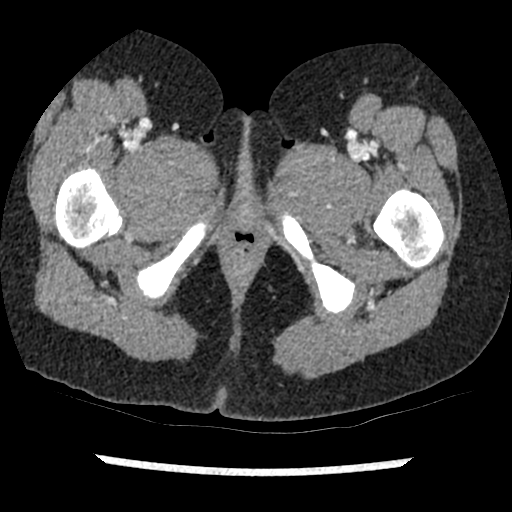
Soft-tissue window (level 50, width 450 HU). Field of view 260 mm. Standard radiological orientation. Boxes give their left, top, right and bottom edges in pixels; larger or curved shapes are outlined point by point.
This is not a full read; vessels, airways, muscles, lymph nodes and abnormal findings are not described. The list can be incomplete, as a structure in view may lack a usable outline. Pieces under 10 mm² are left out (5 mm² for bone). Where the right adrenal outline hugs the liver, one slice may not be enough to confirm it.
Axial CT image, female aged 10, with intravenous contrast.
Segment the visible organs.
Right proximal femur: outline (87, 167) (92, 167) (98, 172) (121, 214) (122, 225) (116, 234) (106, 236) (88, 247) (77, 248) (66, 242) (56, 229) (55, 203) (60, 186) (66, 177); 10.3 cm². Rectum at outline (236, 226) (251, 226) (257, 234) (257, 248) (254, 253) (247, 259) (243, 259) (235, 255) (230, 247) (228, 237) (230, 232); 2.1 cm². Left proximal femur: outline (402, 188) (420, 194) (428, 202) (443, 230) (443, 240) (437, 254) (431, 262) (422, 267) (412, 267) (405, 263) (377, 236) (372, 227) (387, 198) (394, 191); 10.0 cm². Other bones: outline (200, 222) (205, 225) (204, 235) (175, 272) (167, 289) (157, 297) (145, 295) (137, 282) (139, 272) (168, 256) (175, 249) (186, 232) (192, 226); outline (285, 215) (294, 218) (306, 235) (313, 260) (319, 264) (328, 266) (354, 284) (351, 301) (344, 309) (333, 312) (326, 309) (323, 305) (312, 271) (312, 261) (302, 255) (284, 235) (282, 221). Skin surface: outline (139, 32) (160, 36) (191, 52) (211, 72) (224, 97) (243, 109) (261, 106) (284, 77) (299, 65) (341, 48) (372, 43) (392, 44) (424, 64) (452, 93) (477, 129) (510, 211) (510, 300) (495, 333) (481, 353) (445, 381) (396, 401) (332, 417) (283, 423) (242, 421) (153, 405) (111, 403) (54, 382) (32, 370) (20, 353) (1, 300) (1, 211) (30, 136) (53, 100) (98, 55) (123, 38).